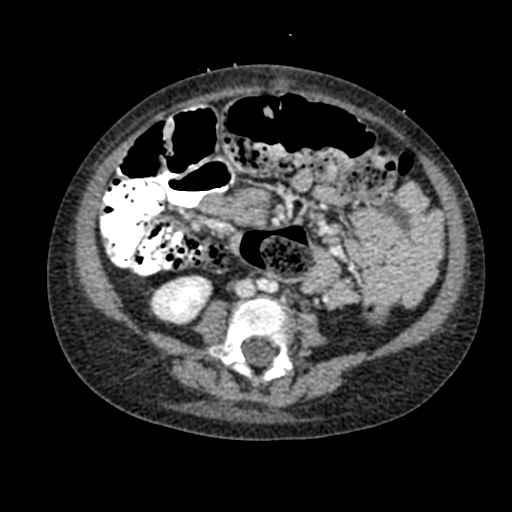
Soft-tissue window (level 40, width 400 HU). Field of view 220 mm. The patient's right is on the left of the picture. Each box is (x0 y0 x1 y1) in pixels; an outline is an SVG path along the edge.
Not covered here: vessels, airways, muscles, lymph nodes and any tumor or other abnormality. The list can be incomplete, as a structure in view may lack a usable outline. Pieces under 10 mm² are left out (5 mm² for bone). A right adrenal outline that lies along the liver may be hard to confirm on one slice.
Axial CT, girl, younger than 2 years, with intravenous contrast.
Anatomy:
The small bowel is at (196 187 270 225); (291 169 312 192); outline M318 246L327 252L337 264L341 281L344 285L359 296V301L357 303H344L333 310L328 311L320 294L310 295L305 294L300 290L301 284L311 278L321 266Z; (312 186 352 205); outline M412 181L429 200L422 213L428 216L436 209L443 212L444 253L437 275L424 297L406 309L401 297L390 303L362 292L365 287L362 269L347 253L344 241L358 239L349 216L352 211L372 206Z; area 24.7 cm². The large bowel is at outline M280 92H304L315 100L355 109L378 130L381 146L394 155L405 148L415 156L412 175L391 191L373 197H359L318 183L308 166L276 175L238 171L237 179L228 189L207 192L188 207L168 201L162 209V214L180 222L195 236H209L221 241H228L233 233L251 226L303 222L315 244L318 266L311 275L298 282L285 283L274 279L250 267L236 255L229 260V268L223 272L190 267L170 271L159 269L143 275L129 267L113 264L102 244L99 223L101 200L133 140L165 115L187 106L201 103L218 105L244 94Z; (361 297 390 326); area 63.9 cm². Right kidney: (150 275 212 323); area 4.0 cm². The bone is at outline M258 297H267L277 301L283 307L286 316L285 329L281 340L285 346V353L291 367L285 368L282 375L270 379H265L264 376L274 366V360L279 355L281 346L265 337L253 336L241 341L240 350L244 358L243 364L249 370L248 375L234 367L236 361L227 364L220 357L229 353L224 349V346L235 313L242 304Z. Body surface (skin) at outline M244 64H277L314 70L347 80L380 96L429 135L447 156L469 194L481 231L485 260L479 324L465 356L445 383L421 405L396 419L358 431L311 439L248 441L197 435L139 419L111 405L82 381L60 347L48 306L47 255L56 214L80 164L115 122L151 94L195 74Z.